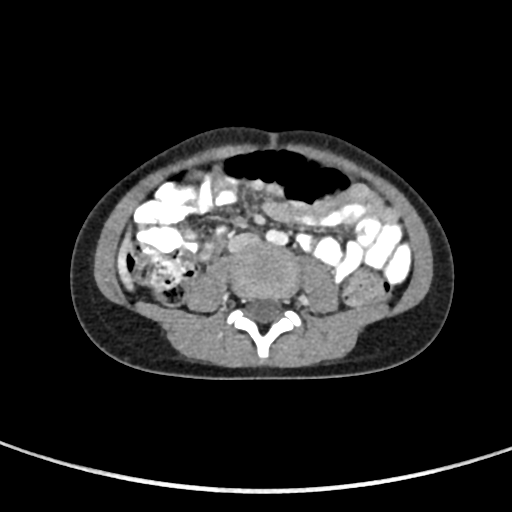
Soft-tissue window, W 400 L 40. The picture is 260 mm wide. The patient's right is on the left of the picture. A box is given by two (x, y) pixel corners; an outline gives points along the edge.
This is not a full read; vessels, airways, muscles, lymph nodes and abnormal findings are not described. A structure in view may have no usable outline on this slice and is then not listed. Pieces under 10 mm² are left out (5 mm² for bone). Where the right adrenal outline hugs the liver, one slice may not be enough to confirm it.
CT, axial slice, female aged 5, contrast given.
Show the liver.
Outline (128, 225) (130, 227) (130, 239) (125, 251) (124, 263) (125, 269) (133, 286) (132, 291) (127, 290) (123, 285) (119, 276) (117, 263) (120, 247).
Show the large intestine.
Outline (136, 241) (145, 242) (163, 254) (183, 247) (195, 255) (199, 269) (196, 276) (190, 280) (186, 299) (181, 305) (165, 305) (157, 300) (149, 288) (132, 281) (126, 266) (126, 257) (130, 245); (164, 168)-(188, 182); (199, 163)-(213, 171); outline (267, 148) (284, 148) (299, 152) (318, 161) (320, 168) (340, 168) (350, 176) (352, 184) (344, 191) (309, 204) (287, 200) (282, 193) (286, 185) (281, 187) (266, 182) (238, 180) (228, 176) (222, 169) (221, 161) (226, 156); (342, 266)-(395, 306).
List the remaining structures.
- Small intestine: outline (216, 163) (231, 180) (278, 187) (286, 202) (307, 206) (342, 194) (357, 183) (367, 184) (396, 211) (403, 227) (402, 238) (411, 249) (411, 264) (406, 278) (394, 283) (377, 268) (361, 263) (336, 284) (334, 269) (303, 250) (294, 235) (331, 236) (343, 249) (347, 241) (355, 238) (353, 228) (347, 224) (321, 227) (274, 220) (260, 208) (263, 193) (250, 187) (240, 187) (238, 200) (234, 203) (218, 206) (204, 214) (191, 214) (184, 219) (201, 240) (220, 225) (229, 228) (219, 252) (204, 262) (185, 245) (161, 251) (136, 237) (134, 213) (143, 202) (153, 199) (159, 186) (179, 185) (192, 170) (207, 173)
- Bones: outline (236, 310) (239, 310) (242, 313) (243, 317) (247, 318) (255, 324) (257, 331) (261, 336) (264, 336) (275, 323) (284, 318) (286, 316) (285, 313) (287, 311) (292, 311) (295, 313) (299, 318) (300, 323) (299, 325) (294, 325) (290, 330) (281, 332) (269, 345) (267, 356) (261, 357) (258, 354) (256, 343) (250, 334) (244, 329) (237, 328) (233, 322) (228, 323) (228, 317) (232, 312)
- Skin surface: outline (225, 126) (313, 130) (331, 134) (382, 161) (422, 197) (437, 218) (449, 244) (453, 262) (453, 293) (441, 329) (421, 352) (394, 367) (360, 375) (317, 379) (213, 380) (136, 369) (112, 358) (94, 344) (77, 317) (70, 289) (72, 253) (87, 216) (109, 189) (143, 162) (190, 136)